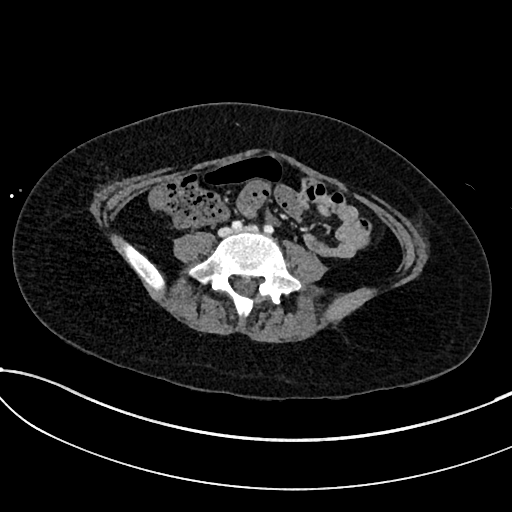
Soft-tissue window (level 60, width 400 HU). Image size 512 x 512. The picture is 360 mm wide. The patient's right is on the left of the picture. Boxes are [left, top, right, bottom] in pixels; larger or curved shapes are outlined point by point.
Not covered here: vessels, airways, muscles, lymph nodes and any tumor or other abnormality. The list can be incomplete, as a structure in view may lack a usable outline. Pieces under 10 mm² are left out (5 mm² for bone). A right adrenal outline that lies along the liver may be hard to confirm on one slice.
Axial CT, boy aged 12, contrast given.
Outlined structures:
Small intestine: outline 302,178 319,180 328,189 341,192 345,201 357,208 360,216 372,223 369,243 353,257 323,257 304,243 302,235 310,233 333,248 340,244 334,234 343,224 343,220 335,214 321,214 313,201 308,203 303,218 298,221 281,208 272,194 258,209 255,219 245,218 234,205 244,186 253,180 284,184 297,191; about 24.1 cm² on this slice. Large intestine at outline 190,173 197,174 198,184 202,188 219,195 230,211 230,217 227,221 211,223 192,230 180,230 175,226 168,213 155,213 151,210 147,196 154,186; outline 251,156 267,156 280,161 283,165 281,179 274,182 262,178 254,178 233,185 209,185 204,181 204,175 210,170; [265, 210, 281, 226]; about 24.4 cm² on this slice. The skeleton is at outline 128,247 134,249 155,268 162,279 162,283 159,287 151,285 132,264 126,253 126,249; outline 244,233 260,234 271,240 279,250 287,272 299,283 298,288 287,293 283,292 279,296 279,301 275,303 268,294 260,292 260,285 265,280 262,275 230,274 227,278 230,287 251,301 251,308 246,314 237,310 228,292 215,289 210,280 202,282 190,273 193,268 207,260 223,240. Outer skin contour at outline 215,102 244,102 287,111 299,110 350,124 403,156 449,199 479,240 491,280 485,327 477,345 459,366 416,385 382,389 344,399 244,399 223,393 193,391 115,367 64,342 40,321 22,295 12,259 16,223 26,197 38,180 66,153 101,134 169,110.